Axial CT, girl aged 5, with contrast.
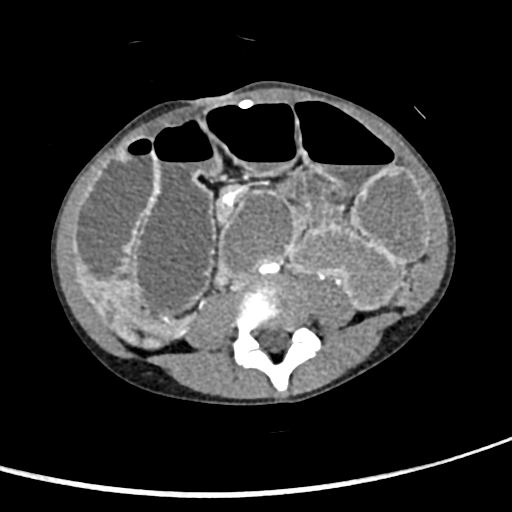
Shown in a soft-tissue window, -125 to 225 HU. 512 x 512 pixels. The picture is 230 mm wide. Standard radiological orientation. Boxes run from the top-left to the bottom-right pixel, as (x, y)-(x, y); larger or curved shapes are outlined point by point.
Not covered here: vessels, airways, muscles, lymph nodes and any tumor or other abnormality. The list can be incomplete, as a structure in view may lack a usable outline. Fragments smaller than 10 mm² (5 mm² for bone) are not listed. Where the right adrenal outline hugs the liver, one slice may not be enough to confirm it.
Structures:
- Small intestine: outline (302, 98) (332, 102) (363, 120) (395, 150) (397, 162) (414, 176) (423, 193) (429, 222) (427, 247) (420, 256) (405, 265) (400, 281) (383, 305) (374, 309) (356, 307) (340, 275) (300, 271) (287, 255) (266, 261) (251, 273) (241, 276) (229, 275) (221, 269) (216, 257) (208, 284) (200, 297) (188, 308) (163, 318) (143, 308) (126, 279) (99, 283) (90, 276) (75, 252) (74, 219) (96, 173) (117, 148) (131, 138) (149, 136) (164, 126) (200, 116) (218, 104)
- Large intestine: outline (78, 264) (96, 284) (111, 285) (120, 281) (126, 282) (140, 308) (160, 322) (169, 323) (195, 312) (190, 327) (177, 339) (156, 347) (140, 347) (126, 341) (111, 330) (89, 304) (77, 276); (213, 272)-(228, 287); outline (418, 261) (420, 261) (422, 264) (422, 272) (414, 293) (404, 304) (398, 306) (390, 305) (389, 304) (391, 300) (402, 285) (410, 268)
- Bones: outline (258, 291) (265, 292) (268, 302) (275, 311) (259, 322) (250, 331) (250, 334) (258, 348) (273, 364) (277, 365) (283, 361) (297, 330) (307, 329) (319, 341) (316, 352) (290, 372) (287, 385) (281, 390) (274, 385) (265, 372) (240, 364) (234, 354) (234, 344) (239, 334) (238, 319) (244, 302) (248, 296)
- Skin surface: outline (259, 82) (292, 84) (364, 110) (388, 124) (421, 155) (443, 189) (453, 220) (455, 257) (449, 283) (432, 313) (403, 346) (356, 377) (313, 397) (265, 405) (222, 405) (147, 391) (119, 377) (99, 361) (79, 338) (62, 309) (54, 287) (50, 257) (58, 210) (68, 188) (85, 164) (146, 110) (177, 100) (219, 98)